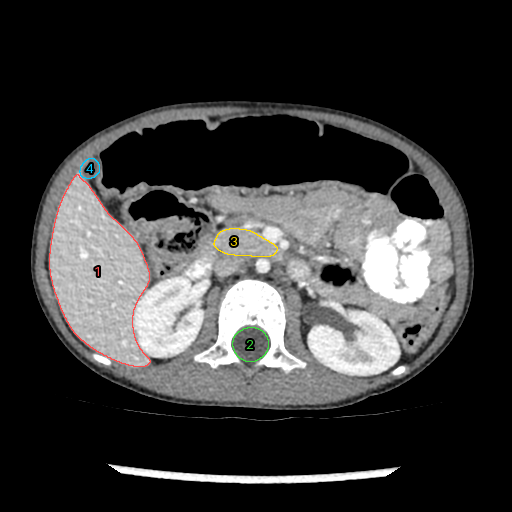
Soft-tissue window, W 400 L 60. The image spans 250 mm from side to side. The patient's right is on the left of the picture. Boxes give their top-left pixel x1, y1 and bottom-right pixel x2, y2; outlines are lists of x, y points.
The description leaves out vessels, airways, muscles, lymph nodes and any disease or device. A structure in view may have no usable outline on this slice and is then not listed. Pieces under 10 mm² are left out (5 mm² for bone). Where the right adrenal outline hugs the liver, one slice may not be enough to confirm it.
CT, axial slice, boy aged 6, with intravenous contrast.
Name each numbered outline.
1: liver
2: spinal canal
3: pancreas
4: gallbladder
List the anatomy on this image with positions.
| Structure | Location |
|---|---|
| Liver | outline [76, 174, 137, 242, 147, 264, 149, 281, 132, 316, 135, 339, 150, 360, 145, 366, 111, 359, 81, 340, 66, 321, 54, 292, 49, 269, 52, 232, 62, 197]; about 29.9 cm² on this slice |
| Gallbladder | x1=79 y1=158 x2=99 y2=178 |
| Large intestine | outline [268, 111, 302, 115, 379, 138, 402, 150, 411, 159, 411, 167, 385, 197, 323, 186, 283, 191, 222, 189, 185, 195, 185, 201, 210, 213, 215, 223, 213, 235, 180, 271, 165, 277, 155, 276, 144, 246, 122, 218, 122, 200, 118, 197, 102, 199, 94, 183, 101, 171, 97, 156, 99, 150, 129, 130, 176, 118, 203, 116, 214, 122, 229, 116]; outline [444, 283, 448, 285, 448, 295, 439, 320, 430, 336, 416, 351, 409, 353, 404, 349, 403, 344, 396, 335, 395, 327, 399, 322, 411, 319, 422, 305, 434, 297, 438, 287]; about 66.7 cm² on this slice |
| Right kidney | outline [176, 276, 188, 279, 191, 287, 187, 295, 187, 303, 174, 313, 171, 329, 173, 331, 175, 329, 184, 314, 195, 309, 204, 311, 203, 320, 193, 341, 185, 350, 173, 357, 158, 358, 142, 349, 136, 334, 134, 314, 140, 299, 150, 288]; about 9.5 cm² on this slice |
| Duodenum | x1=183 y1=247 x2=216 y2=280; x1=285 y1=256 x2=310 y2=280; about 2.9 cm² on this slice |
| Small intestine | outline [416, 172, 427, 177, 447, 213, 455, 270, 411, 317, 403, 319, 382, 317, 363, 305, 326, 297, 312, 287, 310, 262, 327, 262, 337, 257, 331, 241, 309, 246, 264, 219, 232, 224, 224, 213, 205, 199, 208, 193, 218, 191, 255, 196, 322, 188, 362, 198, 385, 199, 401, 179]; about 45.3 cm² on this slice |
| Pancreas | x1=213 y1=228 x2=277 y2=256; about 3.3 cm² on this slice |
| Spinal canal | x1=232 y1=327 x2=268 y2=361 |
| Left kidney | outline [349, 308, 371, 312, 390, 329, 400, 348, 400, 356, 395, 364, 372, 375, 356, 375, 332, 369, 312, 354, 306, 336, 309, 329, 315, 325, 321, 324, 336, 329, 349, 342, 356, 340, 354, 332, 360, 327, 357, 323, 348, 320, 346, 310]; about 9.9 cm² on this slice |
| Skeleton | x1=94 y1=354 x2=110 y2=364; outline [248, 279, 264, 282, 279, 294, 285, 315, 284, 347, 291, 355, 304, 362, 304, 367, 294, 367, 286, 371, 279, 366, 259, 364, 271, 342, 268, 333, 256, 323, 241, 326, 231, 339, 231, 348, 238, 361, 212, 367, 207, 362, 194, 358, 217, 341, 220, 307, 228, 290, 238, 282]; x1=393 y1=366 x2=405 y2=374 |
| Outer skin contour | outline [210, 101, 312, 106, 360, 116, 420, 146, 445, 169, 462, 198, 469, 220, 473, 282, 469, 305, 459, 328, 439, 355, 420, 372, 393, 389, 337, 409, 278, 411, 202, 407, 154, 399, 120, 386, 86, 366, 60, 340, 40, 305, 31, 270, 34, 222, 52, 174, 76, 147, 111, 126, 157, 108] |